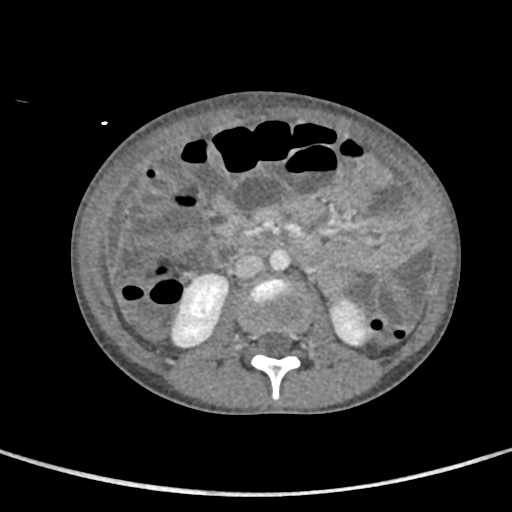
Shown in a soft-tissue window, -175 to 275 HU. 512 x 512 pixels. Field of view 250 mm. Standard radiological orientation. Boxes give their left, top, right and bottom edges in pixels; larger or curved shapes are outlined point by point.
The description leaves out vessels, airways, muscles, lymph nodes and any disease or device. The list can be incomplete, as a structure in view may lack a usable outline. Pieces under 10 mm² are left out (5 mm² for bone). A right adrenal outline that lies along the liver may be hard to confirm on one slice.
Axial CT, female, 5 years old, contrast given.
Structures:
Large intestine: outline (200, 244) (208, 250) (212, 267) (179, 267) (178, 275) (183, 290) (169, 332) (160, 341) (149, 338) (125, 318) (117, 302) (113, 282) (121, 255) (136, 249) (180, 250); left=170, top=154, right=176, bottom=161; left=173, top=193, right=197, bottom=207; left=178, top=138, right=208, bottom=169; outline (265, 119) (279, 119) (290, 123) (313, 122) (332, 126) (338, 131) (338, 139) (333, 145) (311, 144) (300, 147) (278, 163) (261, 163) (246, 172) (228, 172) (211, 136) (222, 128); left=338, top=137, right=364, bottom=158; left=369, top=313, right=409, bottom=348
Small intestine: outline (210, 143) (223, 170) (230, 175) (253, 172) (261, 165) (283, 164) (295, 152) (318, 145) (333, 148) (340, 156) (351, 160) (363, 158) (370, 150) (391, 166) (423, 204) (435, 244) (433, 275) (416, 326) (411, 329) (408, 325) (395, 323) (381, 311) (368, 316) (363, 307) (350, 297) (327, 297) (318, 283) (318, 269) (311, 265) (300, 267) (293, 261) (287, 250) (286, 234) (308, 239) (353, 232) (361, 242) (370, 245) (379, 245) (386, 239) (388, 233) (385, 230) (365, 224) (366, 215) (360, 208) (353, 205) (340, 211) (327, 197) (315, 198) (327, 208) (327, 222) (321, 229) (309, 231) (273, 210) (219, 212) (203, 189) (195, 193) (180, 191) (172, 194) (173, 203) (179, 208) (196, 209) (212, 224) (208, 239) (204, 243) (179, 248) (126, 247) (128, 213) (150, 162) (177, 144) (177, 151) (172, 152) (168, 160) (196, 171) (208, 165)
Right kidney: outline (207, 273) (219, 274) (226, 279) (228, 290) (223, 305) (212, 333) (204, 342) (193, 347) (180, 347) (174, 343) (171, 336) (172, 326) (180, 303) (189, 285) (197, 277)
Duodenum: outline (226, 237) (276, 239) (283, 241) (286, 245) (284, 247) (278, 247) (272, 250) (266, 257) (253, 252) (245, 253) (230, 264) (218, 268) (212, 259) (210, 245) (213, 241)
Spinal canal: left=258, top=332, right=291, bottom=358
Left kidney: left=328, top=299, right=368, bottom=346
Bones: outline (257, 355) (262, 355) (275, 359) (293, 356) (299, 362) (299, 364) (296, 367) (287, 371) (281, 378) (279, 382) (277, 397) (274, 397) (272, 394) (272, 383) (269, 376) (263, 370) (255, 367) (252, 363) (253, 358); left=253, top=280, right=283, bottom=299
Skin surface: outline (243, 91) (305, 94) (370, 116) (396, 132) (422, 155) (439, 177) (453, 205) (460, 238) (460, 272) (447, 326) (432, 351) (406, 378) (360, 405) (309, 414) (222, 414) (180, 405) (153, 393) (124, 373) (96, 342) (78, 305) (70, 260) (72, 229) (82, 197) (103, 162) (131, 133) (161, 114) (205, 98)